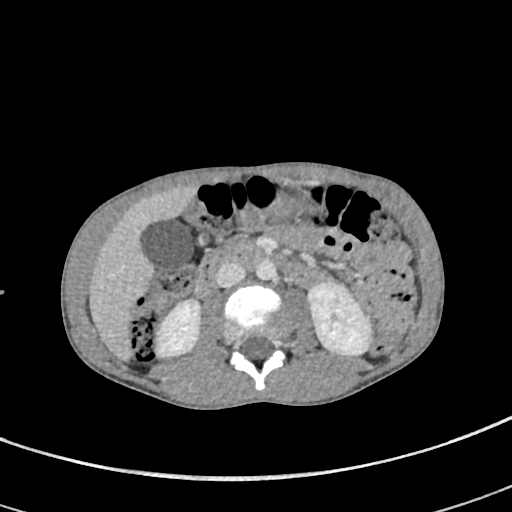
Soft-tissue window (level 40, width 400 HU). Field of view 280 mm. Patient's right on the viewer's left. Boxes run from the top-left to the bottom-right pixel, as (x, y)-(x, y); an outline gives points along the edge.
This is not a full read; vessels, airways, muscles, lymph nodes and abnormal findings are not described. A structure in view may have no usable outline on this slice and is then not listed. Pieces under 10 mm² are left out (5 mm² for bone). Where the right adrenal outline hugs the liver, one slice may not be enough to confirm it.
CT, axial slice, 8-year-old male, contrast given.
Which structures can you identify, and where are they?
Liver: outline (183, 184) (194, 186) (184, 208) (175, 216) (147, 222) (138, 234) (139, 250) (153, 269) (127, 318) (129, 360) (124, 362) (105, 346) (92, 321) (89, 307) (92, 268) (112, 228) (135, 202) (153, 192). The large intestine is at outline (190, 263) (195, 264) (192, 294) (174, 304) (162, 318) (155, 335) (154, 354) (156, 360) (147, 365) (136, 364) (132, 358) (129, 340) (129, 317) (136, 301) (146, 289) (155, 270) (168, 272); outline (256, 173) (263, 174) (276, 182) (280, 190) (279, 194) (264, 208) (252, 204) (242, 207) (237, 212) (236, 230) (219, 237) (212, 237) (206, 231) (197, 231) (181, 217) (202, 182) (237, 180); outline (318, 184) (348, 184) (372, 193) (399, 227) (402, 233) (401, 240) (390, 245) (365, 245) (331, 225) (305, 225) (302, 222) (300, 190) (304, 186); (369, 331)-(402, 357). Gallbladder: (140, 219)-(193, 269). The right kidney is at (157, 299)-(201, 358). Duodenum: outline (245, 238) (252, 240) (267, 254) (276, 252) (300, 260) (308, 266) (323, 268) (330, 272) (333, 278) (319, 281) (306, 290) (285, 277) (268, 259) (262, 259) (252, 271) (239, 261) (228, 260) (221, 263) (215, 270) (215, 280) (219, 290) (207, 297) (197, 298) (195, 295) (196, 275) (204, 254) (228, 241). Stomach: (239, 192)-(300, 226). The small intestine is at outline (296, 223) (305, 227) (335, 228) (366, 247) (392, 246) (402, 241) (408, 244) (413, 252) (410, 265) (417, 287) (417, 306) (405, 334) (392, 329) (374, 332) (368, 314) (347, 283) (336, 275) (349, 264) (348, 261) (286, 247) (262, 233) (267, 226). Left kidney: outline (331, 280) (338, 280) (346, 286) (371, 326) (371, 343) (368, 349) (359, 355) (332, 353) (321, 344) (316, 334) (308, 293) (315, 285). Bones: (226, 286)-(279, 326); outline (276, 352) (282, 354) (283, 358) (281, 364) (278, 367) (271, 370) (265, 376) (263, 380) (263, 385) (260, 388) (257, 387) (254, 379) (248, 373) (238, 369) (232, 361) (232, 358) (235, 354) (240, 354) (257, 371) (261, 371) (266, 362). Skin surface at outline (297, 161) (331, 164) (386, 178) (407, 192) (427, 217) (441, 254) (445, 289) (437, 330) (418, 356) (380, 381) (329, 403) (281, 405) (264, 402) (224, 409) (190, 409) (167, 403) (101, 375) (78, 356) (62, 319) (62, 272) (76, 233) (101, 204) (137, 184) (171, 172).